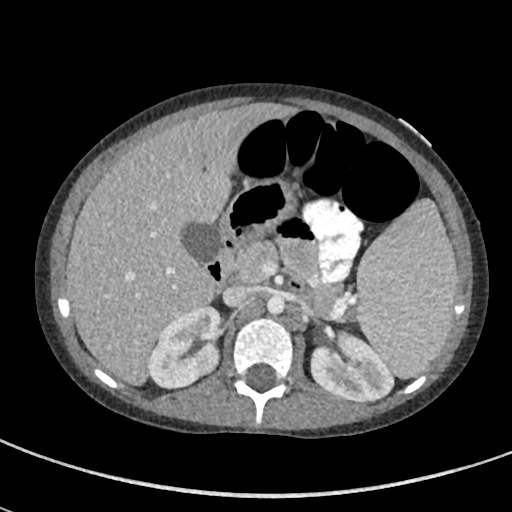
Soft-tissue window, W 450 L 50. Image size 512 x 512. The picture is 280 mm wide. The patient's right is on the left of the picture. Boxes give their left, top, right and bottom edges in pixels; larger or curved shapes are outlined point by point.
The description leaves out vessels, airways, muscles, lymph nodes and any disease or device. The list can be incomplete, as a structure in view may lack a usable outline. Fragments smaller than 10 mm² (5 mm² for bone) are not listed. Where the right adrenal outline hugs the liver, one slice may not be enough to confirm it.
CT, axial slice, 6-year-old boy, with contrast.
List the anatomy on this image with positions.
- Liver: outline (256, 103) (288, 105) (296, 110) (289, 115) (268, 117) (242, 136) (235, 150) (230, 191) (216, 219) (190, 219) (177, 232) (179, 246) (201, 268) (211, 286) (213, 298) (209, 303) (172, 318) (151, 350) (145, 382) (138, 386) (127, 383) (92, 355) (74, 317) (67, 268) (80, 212) (103, 176) (147, 138) (187, 120)
- Right kidney: outline (203, 307) (212, 307) (218, 312) (219, 324) (213, 331) (200, 333) (181, 357) (192, 357) (209, 342) (219, 353) (217, 365) (207, 375) (201, 375) (182, 387) (167, 388) (158, 385) (150, 372) (150, 359) (161, 333) (175, 318)
- Gallbladder: left=179, top=221, right=221, bottom=262
- Duodenum: outline (220, 249) (223, 249) (228, 254) (231, 254) (233, 256) (233, 261) (236, 270) (229, 278) (225, 289) (222, 292) (218, 293) (208, 278) (204, 270) (204, 265) (212, 260)
- Stomach: outline (267, 179) (283, 180) (292, 192) (293, 202) (281, 219) (263, 237) (248, 241) (242, 244) (236, 252) (230, 253) (224, 248) (222, 242) (220, 218) (240, 191) (251, 184)
- Pancreas: left=236, top=239, right=279, bottom=284; left=313, top=284, right=344, bottom=317
- Large intestine: outline (300, 110) (316, 110) (330, 120) (348, 122) (362, 132) (366, 143) (381, 140) (401, 152) (420, 180) (419, 191) (412, 202) (393, 219) (373, 223) (356, 216) (342, 201) (339, 189) (324, 197) (307, 188) (292, 165) (277, 176) (251, 178) (243, 174) (236, 165) (236, 154) (243, 137) (265, 120) (286, 118)
- Spinal canal: left=246, top=364, right=275, bottom=391
- Small intestine: outline (328, 198) (340, 202) (360, 220) (363, 230) (349, 274) (342, 282) (322, 282) (316, 288) (310, 305) (288, 286) (289, 274) (283, 266) (274, 229) (286, 216) (299, 213) (307, 202)
- Left kidney: outline (339, 330) (347, 332) (368, 345) (390, 371) (393, 385) (384, 396) (371, 401) (349, 399) (329, 392) (314, 379) (310, 360) (317, 347) (326, 346) (336, 352) (346, 363) (349, 360) (337, 344)
- Spleen: outline (422, 198) (430, 199) (439, 213) (453, 252) (456, 284) (451, 324) (443, 346) (420, 373) (402, 378) (379, 356) (362, 330) (357, 313) (357, 269) (368, 247)
- Bones: left=58, top=299, right=69, bottom=316; left=95, top=369, right=116, bottom=387; left=234, top=320, right=291, bottom=376; outline (238, 381) (242, 381) (259, 394) (262, 394) (280, 385) (283, 385) (285, 389) (280, 397) (270, 397) (265, 402) (260, 421) (258, 422) (256, 420) (256, 405) (248, 395) (242, 393) (241, 394) (238, 392) (235, 385); left=405, top=376, right=425, bottom=393
- Skin surface: outline (242, 82) (277, 82) (334, 90) (365, 100) (400, 118) (433, 147) (459, 182) (475, 212) (485, 245) (488, 270) (487, 308) (481, 333) (469, 360) (453, 382) (428, 405) (396, 423) (358, 435) (319, 439) (255, 433) (184, 434) (167, 431) (123, 417) (90, 397) (63, 369) (44, 336) (34, 291) (36, 248) (46, 212) (70, 171) (98, 141) (142, 110) (191, 90)